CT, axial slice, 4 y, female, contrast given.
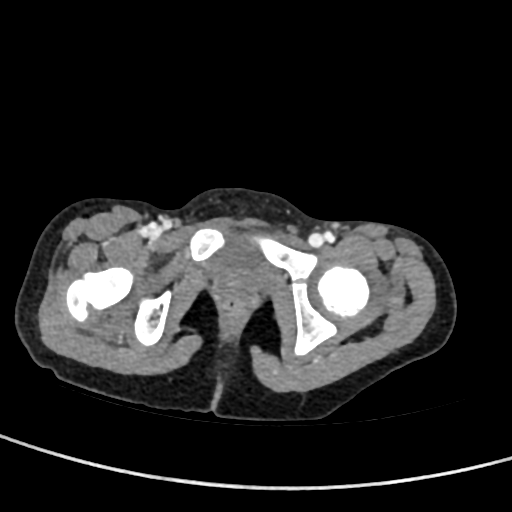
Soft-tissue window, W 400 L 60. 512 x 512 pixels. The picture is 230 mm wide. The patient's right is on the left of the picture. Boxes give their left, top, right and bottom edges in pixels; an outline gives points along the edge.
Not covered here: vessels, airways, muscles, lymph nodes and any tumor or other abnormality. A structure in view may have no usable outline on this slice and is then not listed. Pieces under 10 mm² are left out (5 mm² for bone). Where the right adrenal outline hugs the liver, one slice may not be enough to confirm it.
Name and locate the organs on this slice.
[{"structure": "urinary bladder", "location": ["left=203, top=231, right=263, bottom=274"]},
{"structure": "rectum", "location": ["left=222, top=295, right=243, bottom=316"]},
{"structure": "right proximal femur", "location": ["left=66, top=266, right=132, bottom=320"]},
{"structure": "left femoral head", "location": ["left=317, top=266, right=369, bottom=316"]},
{"structure": "other bones", "location": ["left=134, top=291, right=171, bottom=345", "left=190, top=229, right=223, bottom=260", "outline (260, 239) (271, 239) (296, 251) (313, 255) (317, 259) (316, 263) (307, 277) (301, 277) (293, 280) (290, 273) (285, 268) (278, 267) (266, 257) (259, 243)", "outline (294, 283) (304, 283) (306, 285) (307, 298) (312, 308) (336, 328) (336, 332) (332, 336) (325, 339) (303, 355) (296, 354) (294, 350) (297, 337) (296, 310) (292, 289) (292, 284)"]},
{"structure": "skin surface", "location": ["outline (218, 188) (267, 192) (319, 218) (382, 222) (419, 235) (441, 257) (453, 284) (455, 319) (449, 336) (431, 354) (379, 380) (333, 413) (308, 421) (240, 421) (145, 407) (70, 385) (33, 360) (16, 330) (16, 301) (36, 243) (59, 212) (89, 198) (121, 198) (176, 206)"]}]